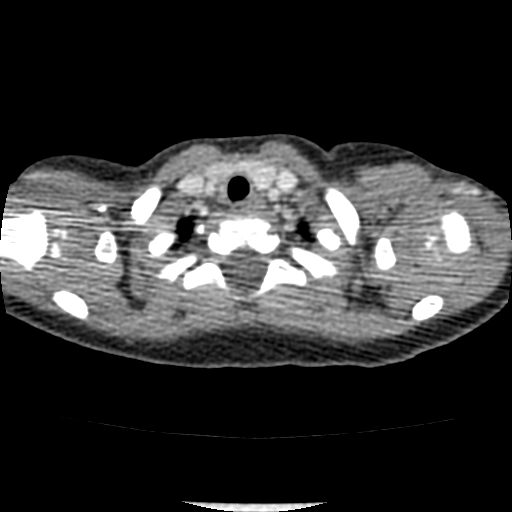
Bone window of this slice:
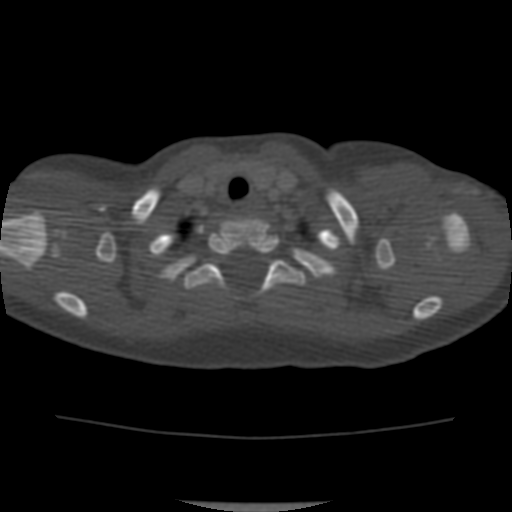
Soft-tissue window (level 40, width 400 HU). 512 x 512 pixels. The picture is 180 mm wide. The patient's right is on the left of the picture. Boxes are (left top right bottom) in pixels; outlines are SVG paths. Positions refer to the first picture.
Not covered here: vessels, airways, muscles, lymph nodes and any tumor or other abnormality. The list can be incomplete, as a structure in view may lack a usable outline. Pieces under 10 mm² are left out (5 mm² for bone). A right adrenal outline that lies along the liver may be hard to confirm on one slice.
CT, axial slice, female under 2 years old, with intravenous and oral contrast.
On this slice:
Right lung: (179 221 190 236)
Spinal canal: (225 252 263 284)
Esophagus: (254 196 266 208)
Skeleton: (0 210 47 269); (54 290 87 318); (95 231 116 262); (131 189 159 222); (149 232 173 256); outline M190 256H193L195 258V261L184 270L185 273L190 272L207 262L212 263L221 272V275L223 277V284L220 285L218 283L217 278L211 277L210 281L197 287L187 289L183 285V280L185 276L184 272L178 274L173 280L160 277L163 273V270L169 265L173 264L182 258Z; (208 218 279 254); outline M278 259H281L291 267L302 271L306 277L305 283L303 285H299L294 283L276 282L266 290L261 291V285L270 263Z; (293 248 334 278); (318 228 340 250); outline M332 190H336L341 193L356 211L358 216V226L354 233L353 241H350L347 238L330 208L327 196Z; (375 238 395 269); (413 295 442 319); (442 211 470 252)
Outer skin contour: outline M255 134H287L322 143L388 144L483 184L510 205V302L465 335L398 362L365 367L251 368L174 366L105 353L42 331L1 306L4 300L0 282V228L5 206L1 205V200L18 177L33 164L60 155L134 162L191 139Z